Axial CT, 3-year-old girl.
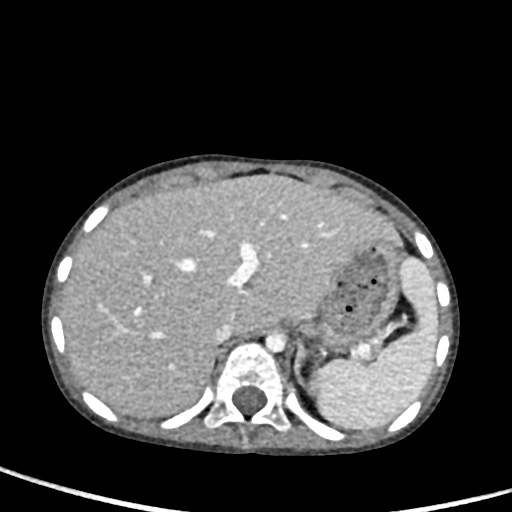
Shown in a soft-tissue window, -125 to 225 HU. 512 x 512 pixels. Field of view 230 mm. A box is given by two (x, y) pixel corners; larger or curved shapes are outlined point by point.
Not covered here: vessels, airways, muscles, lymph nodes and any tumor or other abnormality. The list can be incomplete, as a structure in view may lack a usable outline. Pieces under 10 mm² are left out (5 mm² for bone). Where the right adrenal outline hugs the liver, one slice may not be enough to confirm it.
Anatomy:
| Organ or tissue | Where |
|---|---|
| Spinal canal | (233, 386)-(264, 413) |
| Liver | outline (261, 174) (295, 178) (358, 202) (387, 220) (396, 229) (402, 246) (380, 239) (361, 245) (339, 263) (318, 307) (306, 318) (274, 321) (224, 340) (217, 348) (203, 392) (187, 409) (165, 417) (140, 418) (107, 405) (78, 377) (63, 323) (66, 285) (85, 242) (115, 209) (141, 194) |
| Spleen | outline (411, 255) (425, 265) (436, 296) (437, 342) (429, 377) (417, 396) (390, 421) (363, 430) (334, 425) (323, 417) (309, 395) (309, 377) (320, 365) (332, 359) (369, 360) (416, 327) (414, 311) (400, 282) (400, 264) |
| Stomach | outline (375, 241) (387, 243) (395, 253) (398, 273) (395, 304) (389, 317) (375, 331) (349, 351) (334, 353) (322, 345) (316, 334) (322, 304) (343, 263) (354, 252) |
| Left adrenal gland | outline (298, 339) (303, 346) (321, 355) (320, 364) (317, 364) (309, 359) (307, 359) (303, 364) (300, 370) (300, 375) (304, 379) (304, 387) (299, 384) (293, 370) |
| Skeleton | (52, 319)-(63, 349); (58, 258)-(71, 280); (84, 394)-(113, 419); (85, 208)-(106, 230); outline (207, 390) (209, 390) (212, 393) (213, 398) (202, 409) (187, 421) (176, 427) (164, 426) (164, 423) (169, 419) (193, 407) (201, 399); outline (249, 344) (257, 345) (273, 361) (281, 387) (282, 410) (288, 425) (281, 429) (271, 423) (255, 423) (253, 417) (267, 403) (266, 394) (257, 386) (241, 385) (231, 396) (232, 403) (241, 415) (241, 420) (224, 421) (210, 427) (206, 423) (206, 417) (214, 405) (220, 378) (228, 359) (238, 347); outline (290, 395) (293, 395) (295, 397) (300, 408) (308, 416) (335, 430) (341, 436) (338, 439) (329, 439) (323, 437) (314, 431) (288, 406) (286, 403) (286, 399); (391, 403)-(419, 429); (416, 234)-(431, 256); (436, 337)-(448, 363); (438, 284)-(449, 304) |
| Outer skin contour | outline (201, 154) (307, 159) (341, 166) (392, 192) (427, 227) (453, 279) (459, 308) (459, 338) (443, 394) (430, 415) (414, 431) (389, 445) (350, 455) (306, 460) (259, 455) (213, 457) (155, 449) (122, 439) (93, 424) (66, 399) (51, 371) (42, 337) (43, 292) (60, 244) (83, 212) (123, 178) (159, 162) |